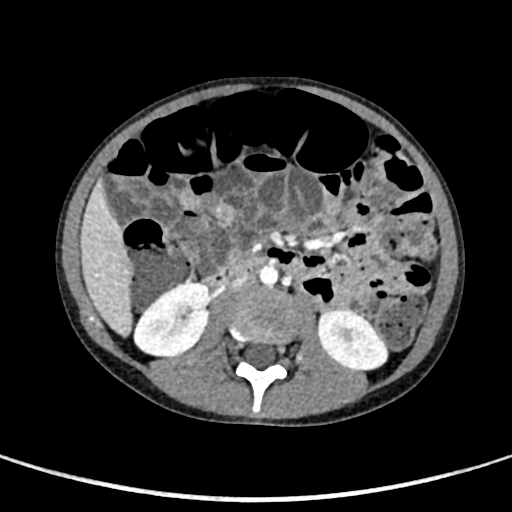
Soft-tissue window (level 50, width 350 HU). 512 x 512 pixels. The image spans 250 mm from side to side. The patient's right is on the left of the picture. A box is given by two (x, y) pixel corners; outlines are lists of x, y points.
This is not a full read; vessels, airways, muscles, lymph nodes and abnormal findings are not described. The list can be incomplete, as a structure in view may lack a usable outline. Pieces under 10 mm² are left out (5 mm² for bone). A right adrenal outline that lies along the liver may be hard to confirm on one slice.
CT, axial slice, female aged 5, contrast given.
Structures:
| Label | Position |
|---|---|
| Liver | outline (99, 178) (103, 199) (117, 226) (127, 263) (130, 313) (130, 330) (127, 335) (118, 333) (100, 315) (88, 291) (82, 269) (82, 220); area 11.9 cm² |
| Small bowel | outline (379, 132) (397, 138) (403, 155) (420, 169) (433, 199) (433, 234) (438, 244) (434, 257) (423, 263) (431, 272) (431, 284) (426, 293) (400, 286) (371, 286) (363, 293) (363, 314) (343, 308) (319, 311) (315, 300) (295, 288) (291, 276) (274, 259) (260, 255) (232, 261) (215, 273) (200, 275) (197, 266) (201, 244) (195, 235) (172, 230) (151, 215) (137, 215) (120, 229) (108, 207) (102, 186) (106, 164) (121, 144) (132, 136) (138, 139) (147, 163) (182, 180) (193, 200) (215, 191) (215, 176) (220, 168) (235, 164) (247, 152) (258, 149) (275, 153) (311, 174) (336, 175) (350, 170) (351, 181) (360, 186) (371, 158) (373, 137); area 80.4 cm² |
| Large bowel | outline (141, 216) (157, 220) (171, 232) (194, 237) (199, 251) (191, 278) (168, 289) (137, 313) (131, 308) (130, 270) (122, 232) (132, 220); outline (282, 87) (299, 88) (336, 101) (355, 111) (366, 122) (370, 141) (363, 158) (365, 170) (359, 185) (353, 181) (351, 168) (336, 173) (315, 173) (270, 149) (251, 148) (236, 162) (218, 167) (213, 173) (213, 191) (194, 198) (183, 179) (149, 162) (138, 131) (151, 120) (190, 104) (205, 104) (234, 92) (274, 91); outline (370, 288) (406, 289) (418, 292) (426, 298) (425, 314) (416, 327) (411, 342) (403, 349) (394, 351) (389, 348) (375, 328) (371, 315) (364, 307) (364, 294); area 55.7 cm² |
| Right kidney | outline (190, 283) (201, 284) (207, 288) (208, 292) (198, 305) (208, 313) (207, 322) (199, 337) (189, 348) (172, 355) (157, 355) (141, 349) (134, 340) (134, 333) (142, 315) (166, 292); area 9.3 cm² |
| Duodenum | outline (255, 257) (263, 258) (264, 263) (261, 268) (254, 273) (235, 273) (221, 285) (218, 286) (211, 286) (204, 280) (204, 278) (218, 273) (225, 267) (233, 263); area 1.9 cm² |
| Vertebral canal | (245, 343)-(274, 366) |
| Left kidney | outline (336, 310) (355, 313) (371, 325) (387, 350) (387, 358) (381, 365) (372, 369) (354, 369) (336, 361) (322, 347) (318, 336) (319, 318) (326, 312); area 7.3 cm² |
| Bone | (231, 330)-(243, 340); outline (242, 362) (249, 364) (258, 371) (264, 371) (270, 366) (275, 365) (281, 366) (286, 371) (286, 374) (283, 378) (277, 377) (267, 385) (261, 396) (259, 409) (257, 411) (253, 410) (254, 389) (251, 382) (247, 378) (239, 376) (236, 373) (238, 366) |
| Body surface (skin) | outline (263, 77) (331, 86) (364, 98) (389, 113) (419, 143) (441, 174) (455, 204) (462, 231) (465, 270) (461, 302) (451, 335) (433, 367) (412, 389) (390, 403) (363, 415) (325, 425) (285, 427) (218, 423) (186, 417) (157, 405) (115, 378) (89, 353) (68, 319) (57, 282) (55, 245) (60, 211) (80, 168) (105, 138) (142, 110) (197, 84) |